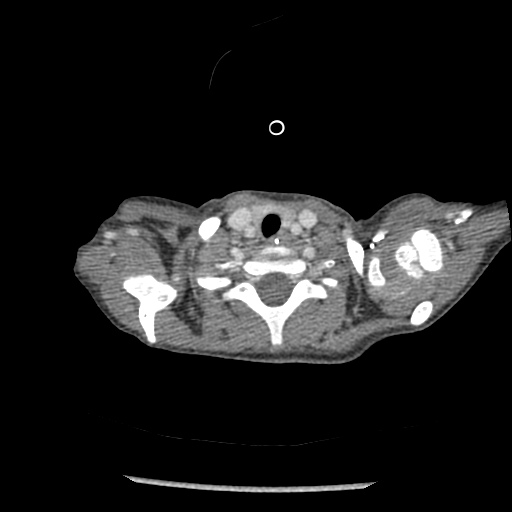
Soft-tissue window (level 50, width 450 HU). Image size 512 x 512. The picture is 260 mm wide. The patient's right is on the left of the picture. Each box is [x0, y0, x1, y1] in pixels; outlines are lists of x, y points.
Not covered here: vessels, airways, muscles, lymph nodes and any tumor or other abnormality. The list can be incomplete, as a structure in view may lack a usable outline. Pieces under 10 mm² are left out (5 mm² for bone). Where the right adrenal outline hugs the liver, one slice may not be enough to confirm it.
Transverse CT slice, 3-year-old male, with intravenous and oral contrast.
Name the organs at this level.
Vertebral canal and esophagus.
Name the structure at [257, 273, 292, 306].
Vertebral canal.
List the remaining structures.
- Esophagus: [266, 235, 286, 246]
- Bone: outline 144,275 150,275 158,282 167,284 176,291 174,298 167,305 158,309 154,313 153,334 155,340 152,342 148,339 139,320 139,299 127,291 123,286 123,283 130,277; [198, 218, 219, 239]; [198, 277, 229, 290]; [222, 264, 227, 267]; outline 305,279 314,285 321,286 324,289 326,296 306,298 294,308 281,326 280,343 272,342 270,328 261,315 244,301 236,298 226,298 224,296 237,285 248,282 252,285 258,297 266,306 278,307 287,301 294,287; [244, 260, 305, 275]; [263, 247, 288, 253]; [327, 280, 335, 285]; [328, 261, 333, 267]; [347, 239, 363, 272]; [368, 258, 384, 285]; [395, 229, 442, 277]; [411, 301, 432, 324]
- Body surface (skin): outline 247,190 315,196 357,216 370,214 408,194 499,204 510,213 510,243 469,290 436,321 423,329 384,339 353,359 332,364 253,362 152,347 112,323 78,278 76,259 81,248 126,200 157,196 200,203